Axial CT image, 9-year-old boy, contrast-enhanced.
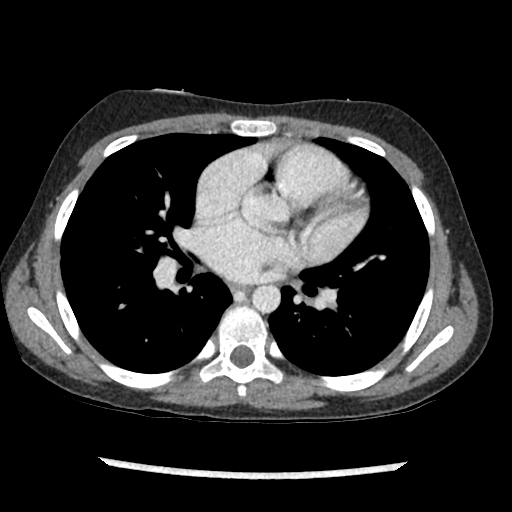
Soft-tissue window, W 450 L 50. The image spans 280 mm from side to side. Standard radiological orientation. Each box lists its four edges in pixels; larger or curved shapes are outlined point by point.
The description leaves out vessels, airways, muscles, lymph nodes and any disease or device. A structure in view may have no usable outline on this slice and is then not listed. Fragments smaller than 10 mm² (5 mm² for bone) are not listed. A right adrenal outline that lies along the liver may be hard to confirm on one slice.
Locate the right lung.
Outline (167, 134) (228, 134) (253, 141) (209, 161) (195, 182) (189, 225) (185, 227) (175, 222) (169, 233) (157, 236) (156, 241) (166, 250) (159, 253) (151, 271) (153, 283) (160, 292) (167, 290) (177, 298) (182, 290) (190, 294) (194, 288) (190, 281) (195, 276) (212, 274) (225, 285) (231, 300) (201, 348) (188, 361) (166, 371) (147, 373) (117, 365) (84, 334) (66, 292) (60, 250) (78, 198) (104, 161) (131, 144) with a hole (165, 189) (170, 191) (172, 206) (164, 223) (153, 212) (163, 205) with a hole (146, 228) (154, 229) (156, 233) (145, 236) (143, 231) with a hole (131, 233) (144, 247) (144, 254) (132, 249) (137, 243); left=175, top=250, right=191, bottom=282.
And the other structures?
Heart: outline (277, 136) (312, 142) (337, 158) (354, 175) (367, 196) (367, 219) (347, 246) (327, 263) (301, 269) (267, 283) (240, 283) (224, 279) (198, 256) (192, 243) (199, 178) (203, 170) (219, 157)
Esophagus: left=226, top=282, right=253, bottom=295
Spinal canal: left=230, top=344, right=254, bottom=367
Left lung: outline (323, 138) (376, 154) (398, 174) (419, 213) (429, 249) (423, 294) (401, 338) (376, 363) (344, 375) (323, 375) (297, 365) (282, 352) (270, 328) (270, 315) (280, 307) (284, 288) (293, 291) (291, 302) (295, 306) (338, 314) (340, 287) (313, 283) (316, 291) (310, 295) (303, 289) (307, 282) (301, 273) (321, 268) (343, 254) (362, 233) (372, 213) (368, 182) (336, 151) (323, 145) (320, 142) with a hole (376, 249) (387, 255) (384, 262) (373, 260) (354, 274) (349, 271) (351, 265)
Bones: outline (30, 307) (35, 308) (44, 315) (55, 332) (70, 350) (69, 353) (66, 353) (45, 330) (38, 326) (30, 318) (28, 314) (28, 308); outline (74, 190) (77, 191) (75, 203) (61, 235) (59, 238) (56, 238) (54, 235) (56, 217) (62, 203) (67, 196); outline (58, 292) (61, 293) (66, 299) (77, 323) (78, 334) (76, 339) (67, 330) (61, 318) (56, 298); outline (103, 364) (140, 374) (164, 374) (170, 372) (170, 379) (161, 385) (150, 388) (128, 386) (111, 378) (101, 367) (101, 365); left=104, top=135, right=136, bottom=156; outline (244, 306) (253, 310) (261, 319) (266, 332) (263, 347) (264, 357) (281, 373) (281, 380) (275, 382) (266, 377) (255, 377) (250, 381) (240, 383) (226, 375) (217, 375) (203, 381) (200, 372) (220, 354) (219, 338) (228, 314) (237, 307) with a hole (241, 343) (247, 345) (255, 356) (254, 361) (244, 368) (238, 368) (229, 360) (233, 348); left=200, top=341, right=213, bottom=357; left=232, top=120, right=275, bottom=135; left=238, top=386, right=245, bottom=395; left=270, top=342, right=281, bottom=356; left=324, top=370, right=384, bottom=391; left=348, top=137, right=384, bottom=155; outline (430, 290) (432, 292) (432, 301) (426, 322) (417, 339) (407, 350) (404, 351) (404, 344) (408, 330) (422, 300); outline (448, 326) (451, 326) (453, 328) (450, 338) (445, 343) (431, 351) (412, 370) (408, 371) (406, 368) (425, 349) (428, 344) (444, 328); outline (414, 187) (417, 188) (423, 194) (431, 208) (434, 217) (433, 233) (430, 233) (428, 231) (418, 209) (412, 191)
Skin surface: outline (129, 89) (180, 90) (256, 104) (361, 100) (388, 104) (408, 114) (430, 135) (449, 167) (487, 275) (492, 323) (485, 347) (475, 362) (448, 387) (403, 411) (333, 422) (268, 420) (236, 423) (155, 411) (124, 411) (65, 391) (38, 374) (20, 353) (1, 299) (1, 255) (22, 224) (54, 154) (71, 128) (99, 101)